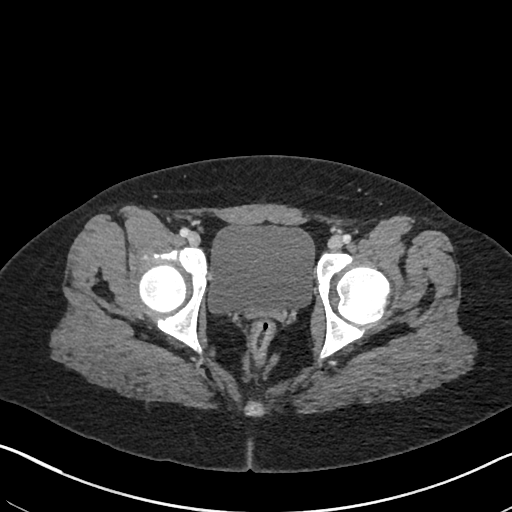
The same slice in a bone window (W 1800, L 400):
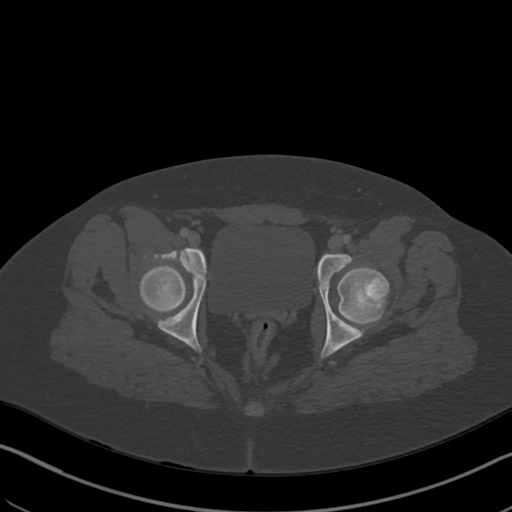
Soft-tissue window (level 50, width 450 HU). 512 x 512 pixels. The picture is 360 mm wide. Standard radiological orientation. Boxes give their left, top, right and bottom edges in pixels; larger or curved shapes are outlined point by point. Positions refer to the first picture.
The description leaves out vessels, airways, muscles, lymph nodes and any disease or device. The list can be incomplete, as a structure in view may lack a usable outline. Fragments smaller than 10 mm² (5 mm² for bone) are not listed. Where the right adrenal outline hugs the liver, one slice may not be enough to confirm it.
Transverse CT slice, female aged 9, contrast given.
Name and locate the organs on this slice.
[{"structure": "right femoral head", "location": ["left=138, top=265, right=185, bottom=312"]},
{"structure": "urinary bladder", "location": ["outline (231, 225) (294, 227) (310, 236) (314, 257) (312, 295) (307, 305) (233, 311) (222, 315) (208, 309) (212, 244) (219, 231)"]},
{"structure": "rectum", "location": ["left=250, top=318, right=275, bottom=367"]},
{"structure": "left femoral head", "location": ["outline (359, 267) (372, 268) (380, 272) (390, 288) (389, 300) (382, 317) (370, 323) (350, 321) (341, 315) (337, 308) (340, 300) (336, 290) (338, 282) (347, 271)"]},
{"structure": "other bones", "location": ["left=154, top=250, right=177, bottom=259", "outline (187, 247) (194, 247) (201, 250) (206, 263) (205, 288) (199, 303) (195, 330) (197, 341) (201, 349) (200, 351) (163, 331) (158, 326) (159, 319) (164, 320) (176, 314) (186, 306) (193, 295) (193, 275) (184, 268) (178, 259) (180, 251)", "outline (326, 253) (347, 254) (352, 259) (330, 277) (328, 301) (331, 310) (340, 319) (363, 330) (363, 332) (358, 338) (332, 353) (321, 357) (320, 355) (326, 340) (326, 311) (318, 289) (317, 266) (321, 257)"]},
{"structure": "skin surface", "location": ["outline (268, 154) (329, 160) (401, 182) (510, 251) (510, 409) (443, 441) (391, 459) (334, 471) (264, 475) (202, 471) (177, 463) (140, 459) (74, 435) (0, 400) (1, 265) (52, 223) (115, 184) (191, 162)"]}]